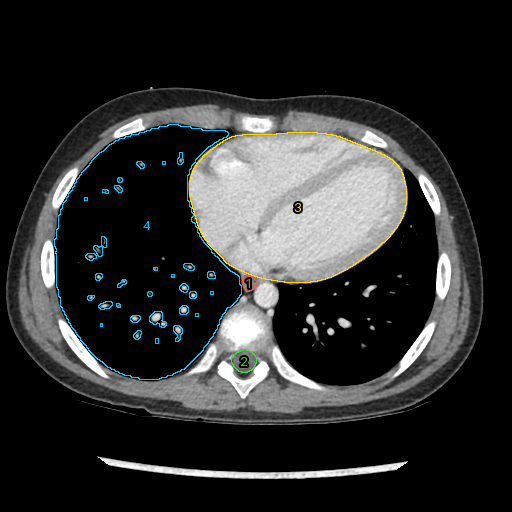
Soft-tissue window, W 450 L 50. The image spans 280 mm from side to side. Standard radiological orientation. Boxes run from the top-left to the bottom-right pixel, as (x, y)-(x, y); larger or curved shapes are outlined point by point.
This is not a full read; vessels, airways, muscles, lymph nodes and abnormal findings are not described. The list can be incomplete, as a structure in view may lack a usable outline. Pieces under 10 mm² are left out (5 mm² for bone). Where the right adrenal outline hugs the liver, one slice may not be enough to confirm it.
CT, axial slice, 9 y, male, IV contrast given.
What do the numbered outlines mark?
1: esophagus
2: spinal canal
3: heart
4: right lung
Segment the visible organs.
Right lung: outline (168, 124) (228, 132) (226, 137) (209, 146) (191, 166) (187, 176) (187, 199) (193, 213) (191, 220) (199, 235) (211, 251) (239, 276) (241, 294) (226, 309) (203, 350) (184, 369) (159, 379) (139, 379) (107, 367) (88, 350) (71, 327) (60, 306) (56, 287) (54, 239) (62, 204) (91, 160) (119, 138) with a hole (155, 311) (162, 313) (161, 320) (166, 323) (163, 327) (149, 320)
Heart: outline (287, 132) (332, 134) (380, 152) (399, 166) (405, 181) (405, 210) (390, 236) (352, 266) (317, 281) (265, 279) (229, 265) (202, 236) (190, 201) (192, 170) (217, 144) (235, 135)
Spinal canal: outline (242, 349) (251, 351) (256, 357) (256, 363) (254, 367) (247, 372) (238, 371) (231, 362) (232, 355)
Esophagus: (242, 275)-(257, 291)
Left lung: outline (407, 173) (417, 181) (433, 215) (437, 258) (429, 314) (405, 352) (376, 377) (341, 385) (317, 381) (288, 360) (276, 338) (274, 315) (280, 299) (279, 286) (286, 284) (300, 290) (306, 284) (331, 280) (378, 251) (408, 214) with a hole (371, 283) (379, 285) (368, 298) (361, 296) (359, 293) with a hole (308, 311) (316, 318) (325, 347) (318, 342) (312, 347) (311, 332) (301, 332) (306, 325) with a hole (339, 315) (349, 319) (354, 328) (341, 328) (335, 322) with a hole (328, 325) (336, 331) (333, 336) (325, 332)
Bones: outline (47, 241) (49, 241) (52, 245) (54, 258) (53, 283) (48, 287) (44, 283) (40, 266) (42, 249); outline (75, 168) (77, 170) (77, 173) (69, 190) (60, 204) (57, 207) (54, 207) (52, 204) (52, 199) (56, 188) (64, 176) (69, 171); outline (60, 320) (63, 321) (70, 328) (81, 344) (104, 372) (106, 377) (100, 375) (89, 367) (80, 359) (70, 347) (59, 327); (114, 119)-(144, 137); (190, 346)-(215, 373); outline (223, 361) (232, 367) (233, 374) (238, 379) (241, 380) (249, 379) (254, 374) (253, 371) (255, 367) (261, 361) (264, 361) (269, 368) (266, 375) (251, 388) (246, 396) (243, 398) (240, 396) (233, 385) (218, 373) (218, 366); outline (241, 312) (252, 315) (257, 321) (260, 320) (264, 332) (247, 345) (241, 345) (234, 349) (234, 343) (222, 334) (222, 325) (224, 321) (234, 313) (239, 314); outline (248, 117) (267, 119) (271, 122) (271, 126) (263, 132) (251, 131) (244, 127) (242, 121) (244, 118); outline (275, 347) (279, 351) (285, 362) (292, 369) (321, 388) (311, 388) (292, 381) (283, 376) (278, 370) (272, 356) (272, 351); (362, 131)-(386, 147); outline (431, 323) (434, 324) (434, 328) (424, 348) (404, 370) (394, 375) (400, 368) (400, 363) (405, 354) (422, 331); outline (420, 175) (428, 179) (438, 196) (440, 204) (440, 209) (438, 213) (436, 213) (433, 210) (422, 190) (419, 181); outline (443, 253) (447, 256) (449, 260) (451, 272) (448, 290) (444, 297) (441, 298) (436, 290) (436, 276) (438, 262)
Skin surface: outline (153, 88) (197, 88) (252, 98) (308, 95) (362, 98) (401, 113) (431, 138) (453, 171) (467, 205) (479, 250) (483, 284) (481, 321) (473, 346) (460, 367) (437, 391) (403, 411) (365, 419) (286, 425) (214, 423) (159, 417) (90, 399) (64, 387) (36, 363) (12, 328) (5, 300) (8, 262) (26, 202) (54, 150) (86, 115) (114, 98)